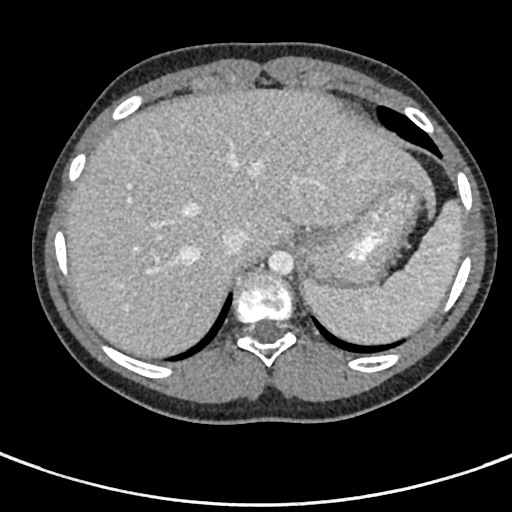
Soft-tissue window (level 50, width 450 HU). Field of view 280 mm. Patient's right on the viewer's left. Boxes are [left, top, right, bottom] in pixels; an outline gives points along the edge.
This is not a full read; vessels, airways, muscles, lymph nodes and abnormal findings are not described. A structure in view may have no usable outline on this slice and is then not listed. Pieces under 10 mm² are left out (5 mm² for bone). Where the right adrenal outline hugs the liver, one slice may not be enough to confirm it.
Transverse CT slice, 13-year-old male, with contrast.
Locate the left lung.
Outline 320,327 338,340 348,344 352,344 355,346 370,346 380,348 369,351 351,351 345,349 327,339 321,331; outline 382,106 401,114 421,129 435,145 437,153 436,154 425,147 413,143 400,136 392,129 389,129 380,120 378,116 378,109.
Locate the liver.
Outline 256,89 305,90 333,96 350,117 408,152 426,171 436,196 433,219 429,220 426,201 417,187 407,183 388,185 348,219 324,227 298,226 289,241 259,260 237,269 229,280 211,324 187,349 161,358 140,357 122,351 104,339 87,320 78,303 68,266 68,218 88,157 110,131 140,112 193,96.
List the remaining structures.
Right lung: outline 226,303 228,303 226,313 214,335 202,347 191,353 188,353 208,335 208,333 216,323
Vertebral canal: outline 262,320 271,320 278,324 280,334 278,338 273,342 265,343 255,338 253,329 255,325
Stomach: outline 393,186 413,188 419,199 419,208 413,225 384,274 365,286 323,283 313,278 304,262 302,240 346,223
Spleen: outline 450,198 458,204 461,214 460,251 451,282 426,322 410,334 389,343 360,344 338,337 316,318 304,297 305,278 340,288 368,288 381,284 407,263
Heart: outline 342,96 351,98 361,103 367,110 367,115 365,117 362,117 346,109 340,102 340,98
Bone: [55, 233, 66, 271]; [70, 155, 85, 179]; outline 106,347 111,348 136,360 166,368 170,372 168,375 164,377 147,377 116,362 106,353 104,350 104,348; outline 134,96 137,96 140,99 138,106 126,116 116,119 113,116 116,108 127,99; outline 276,281 282,284 289,296 290,310 288,315 282,319 263,317 256,321 242,320 238,311 238,300 241,295 244,292 248,292 254,288 264,288; outline 287,334 292,334 295,340 291,345 278,353 269,365 267,365 258,355 252,351 241,347 238,344 238,341 244,337 252,338 261,344 272,344; outline 386,355 394,355 397,359 390,366 377,371 360,371 350,366 350,363 353,360 359,358; outline 408,108 414,108 421,112 431,124 432,129 430,131 427,131 416,124 406,114 406,109; outline 466,259 469,260 469,273 458,296 452,305 447,308 446,304 456,276 462,263; outline 460,174 464,175 467,179 471,192 471,205 468,208 462,201 458,188 458,176
Body surface (skin): outline 214,42 317,42 378,60 404,74 427,95 475,159 491,197 497,226 497,257 491,285 475,322 459,346 428,379 402,397 361,415 325,423 263,421 212,425 183,421 151,411 103,385 68,352 52,328 36,290 32,270 32,232 42,193 64,145 102,91 125,70 161,52